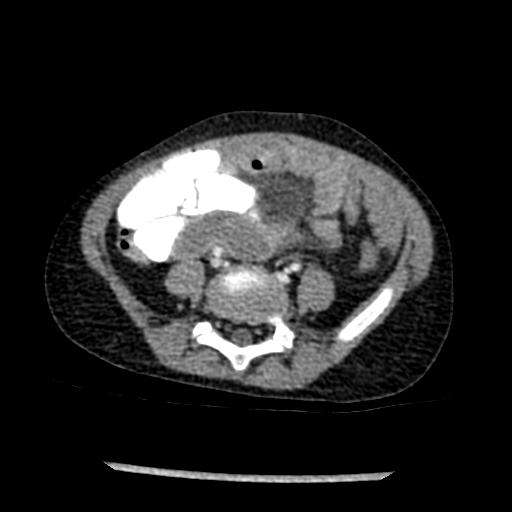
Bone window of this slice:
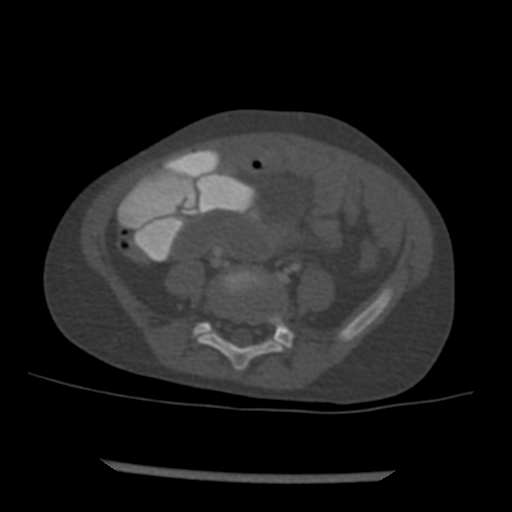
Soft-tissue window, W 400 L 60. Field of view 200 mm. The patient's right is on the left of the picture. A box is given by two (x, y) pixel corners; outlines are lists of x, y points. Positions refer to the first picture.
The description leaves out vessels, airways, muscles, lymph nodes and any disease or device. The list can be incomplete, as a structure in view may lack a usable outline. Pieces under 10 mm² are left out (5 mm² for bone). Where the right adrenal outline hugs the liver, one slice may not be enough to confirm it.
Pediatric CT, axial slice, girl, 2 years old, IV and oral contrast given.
Anatomy:
- Large intestine: outline (116, 228) (121, 228) (126, 231) (133, 231) (132, 241) (146, 256) (148, 261) (144, 263) (131, 261) (117, 249) (114, 242); (305, 233)-(323, 249); outline (348, 164) (368, 172) (394, 198) (402, 215) (402, 235) (394, 250) (378, 245) (378, 239) (370, 232) (372, 228) (366, 219) (368, 212) (361, 201) (359, 202) (359, 214) (354, 225) (349, 225) (345, 220) (344, 203) (348, 183) (346, 167); (353, 234)-(379, 276); 7.0 cm²
- Small intestine: outline (272, 133) (343, 162) (345, 186) (340, 209) (329, 214) (338, 222) (340, 244) (312, 229) (315, 195) (311, 181) (300, 173) (282, 170) (258, 174) (252, 181) (253, 209) (259, 218) (265, 224) (290, 225) (273, 252) (261, 261) (228, 259) (224, 249) (213, 244) (196, 258) (156, 262) (137, 245) (137, 228) (124, 227) (118, 222) (117, 208) (122, 199) (137, 181) (161, 164) (219, 140); 28.2 cm²
- Urinary bladder: (255, 173)-(312, 221); 3.6 cm²
- Bones: outline (276, 317) (293, 334) (291, 347) (284, 346) (281, 351) (271, 351) (254, 356) (243, 369) (236, 369) (232, 362) (218, 349) (198, 342) (197, 337) (193, 333) (193, 329) (199, 323) (207, 322) (211, 326) (212, 331) (226, 342) (240, 348) (254, 346) (273, 338) (277, 323) (272, 321) (272, 319); (226, 273)-(255, 288); outline (385, 289) (390, 291) (389, 301) (377, 317) (351, 339) (346, 340) (341, 337) (341, 331) (353, 319) (365, 310)
- Skin surface: outline (236, 110) (305, 112) (338, 120) (358, 130) (410, 175) (439, 213) (453, 258) (453, 313) (439, 354) (425, 374) (404, 391) (363, 403) (304, 403) (200, 389) (111, 365) (79, 347) (56, 323) (46, 297) (44, 270) (56, 229) (72, 203) (103, 174) (167, 136) (209, 116)